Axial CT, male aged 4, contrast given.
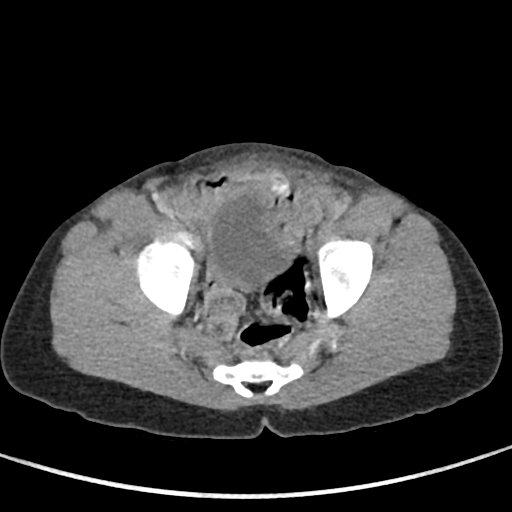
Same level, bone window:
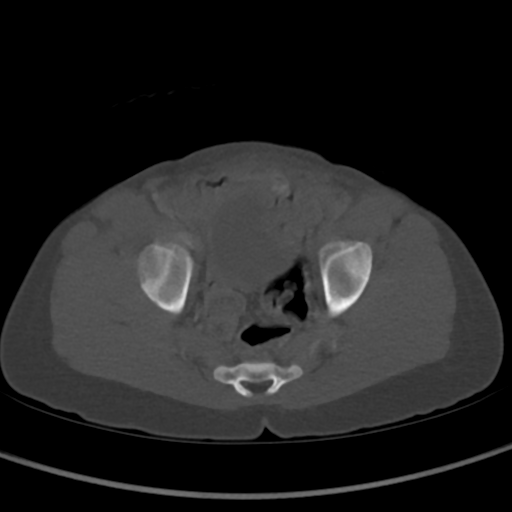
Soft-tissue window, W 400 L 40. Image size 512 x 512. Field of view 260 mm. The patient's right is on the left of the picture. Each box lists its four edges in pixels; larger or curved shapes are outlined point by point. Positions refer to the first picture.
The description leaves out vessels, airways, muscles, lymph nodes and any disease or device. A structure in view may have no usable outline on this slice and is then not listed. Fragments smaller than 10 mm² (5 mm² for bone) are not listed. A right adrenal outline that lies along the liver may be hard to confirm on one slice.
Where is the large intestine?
Outline (301, 248) (306, 252) (311, 265) (310, 320) (296, 334) (278, 345) (251, 352) (242, 350) (236, 344) (235, 336) (244, 323) (259, 310) (260, 287) (282, 271); outline (322, 184) (341, 186) (345, 189) (341, 200) (334, 213) (330, 217) (327, 217) (322, 210) (320, 199) (320, 186); about 13.3 cm² on this slice.
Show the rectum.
Outline (214, 288) (228, 288) (234, 290) (242, 294) (246, 300) (243, 314) (233, 335) (228, 340) (214, 337) (206, 329) (203, 323) (205, 295) (209, 290); about 4.6 cm² on this slice.
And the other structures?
Small intestine: outline (253, 160) (289, 164) (321, 172) (332, 179) (332, 183) (321, 182) (318, 186) (322, 217) (305, 247) (292, 251) (262, 201) (266, 190) (258, 181) (247, 183) (224, 197) (209, 215) (204, 232) (183, 224) (158, 194) (159, 187) (164, 184) (197, 180) (228, 166); outline (207, 260) (216, 277) (222, 282) (229, 284) (232, 287) (213, 286) (205, 291) (203, 290) (204, 280) (207, 271); about 20.1 cm² on this slice
Urinary bladder: outline (252, 183) (263, 188) (261, 202) (287, 243) (291, 259) (265, 281) (251, 287) (240, 287) (224, 281) (215, 273) (207, 250) (207, 226) (210, 216) (222, 201); about 15.8 cm² on this slice
Skeleton: outline (156, 241) (162, 244) (174, 242) (183, 246) (193, 261) (185, 303) (182, 310) (177, 314) (172, 314) (158, 307) (140, 287) (138, 259) (145, 249); left=178, top=234, right=191, bottom=245; outline (246, 361) (269, 361) (282, 368) (287, 368) (292, 364) (296, 364) (301, 368) (302, 373) (299, 377) (283, 384) (272, 394) (266, 393) (273, 382) (271, 379) (263, 379) (259, 381) (243, 380) (240, 383) (252, 394) (249, 397) (239, 394) (231, 384) (223, 383) (214, 378) (213, 372) (219, 365) (232, 367); outline (338, 240) (367, 243) (371, 249) (372, 267) (369, 280) (358, 299) (339, 315) (329, 317) (321, 280) (319, 252) (327, 243)
Outer skin contour: outline (234, 142) (266, 142) (313, 152) (396, 190) (441, 219) (470, 254) (497, 308) (502, 330) (502, 353) (492, 379) (473, 395) (441, 409) (346, 433) (284, 437) (265, 426) (254, 438) (187, 441) (93, 423) (27, 397) (2, 378) (1, 321) (40, 248) (55, 228) (95, 197) (147, 168) (204, 148)